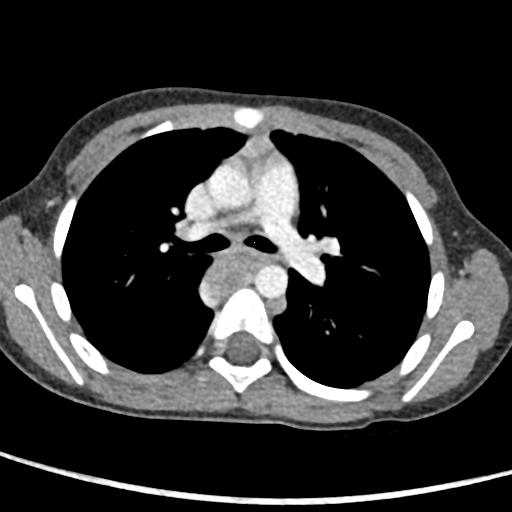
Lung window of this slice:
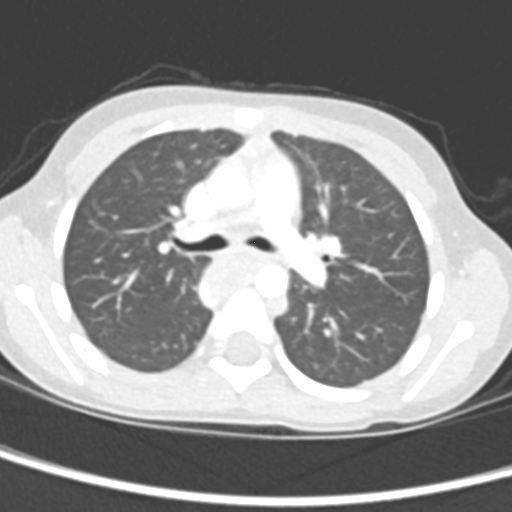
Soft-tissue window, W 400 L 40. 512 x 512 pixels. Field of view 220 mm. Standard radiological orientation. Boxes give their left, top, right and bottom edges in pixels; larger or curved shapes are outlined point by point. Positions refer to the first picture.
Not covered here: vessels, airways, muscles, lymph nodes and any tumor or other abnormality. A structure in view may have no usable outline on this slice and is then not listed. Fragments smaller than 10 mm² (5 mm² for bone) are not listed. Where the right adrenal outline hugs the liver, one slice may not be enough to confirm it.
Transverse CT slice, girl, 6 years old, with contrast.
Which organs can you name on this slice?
Vertebral canal, right lung, left lung, thymus and esophagus.
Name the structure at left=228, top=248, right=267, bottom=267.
Esophagus.
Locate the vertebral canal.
Outline (239, 331) (245, 331) (252, 334) (255, 337) (258, 345) (258, 351) (255, 357) (246, 363) (238, 363) (233, 361) (226, 352) (226, 343) (228, 338) (235, 332).
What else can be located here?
- Right lung: outline (216, 128) (240, 134) (243, 141) (232, 153) (221, 157) (209, 173) (187, 191) (181, 207) (168, 207) (174, 218) (171, 221) (173, 239) (161, 241) (157, 246) (160, 253) (166, 254) (172, 248) (178, 252) (181, 250) (176, 242) (195, 243) (214, 234) (227, 241) (220, 249) (183, 252) (190, 258) (199, 254) (210, 258) (193, 288) (201, 303) (211, 311) (211, 319) (193, 352) (174, 367) (154, 372) (132, 369) (111, 359) (89, 339) (70, 304) (64, 285) (63, 257) (74, 213) (92, 183) (131, 146) (166, 132) (203, 132); area 49.8 cm²
- Left lung: outline (278, 130) (294, 137) (306, 136) (340, 144) (364, 158) (404, 198) (427, 252) (429, 284) (425, 308) (409, 346) (386, 371) (350, 387) (327, 385) (303, 373) (288, 358) (274, 326) (275, 318) (288, 309) (291, 271) (313, 287) (323, 288) (329, 278) (327, 266) (346, 255) (336, 235) (325, 230) (319, 233) (309, 231) (305, 235) (300, 232) (300, 176) (294, 162) (272, 138) with a hole (326, 183) (330, 188) (328, 221) (325, 223) (317, 206) (325, 198) (323, 186) with a hole (357, 263) (375, 267) (382, 278) (362, 270) with a hole (325, 317) (332, 317) (338, 326) (338, 330) (329, 336) (323, 332) (329, 327) (329, 323) (323, 320); area 46.7 cm²
- Thymus: left=242, top=135, right=272, bottom=155
- Bone: outline (21, 284) (31, 288) (34, 294) (34, 299) (37, 308) (46, 325) (58, 345) (67, 356) (82, 379) (82, 382) (80, 384) (74, 379) (65, 364) (56, 353) (36, 315) (26, 304) (16, 297) (14, 290) (16, 286); left=51, top=283, right=70, bottom=320; outline (73, 199) (75, 201) (75, 204) (69, 222) (69, 226) (60, 253) (59, 255) (56, 255) (54, 250) (54, 234) (56, 226) (60, 215) (66, 207) (66, 205) (69, 201); outline (72, 334) (76, 334) (82, 337) (99, 353) (105, 363) (105, 367) (107, 370) (105, 373) (102, 373) (90, 367) (80, 357) (71, 342) (70, 336); left=146, top=121, right=172, bottom=135; outline (215, 357) (222, 358) (231, 366) (246, 368) (251, 367) (260, 359) (265, 358) (269, 362) (270, 369) (249, 383) (240, 392) (236, 390) (224, 376) (209, 364) (210, 361); outline (242, 289) (252, 290) (263, 304) (267, 322) (271, 330) (272, 337) (269, 342) (262, 341) (251, 332) (241, 329) (233, 331) (221, 339) (215, 336) (215, 329) (212, 326) (217, 316) (223, 310) (229, 299); left=234, top=109, right=261, bottom=127; outline (277, 346) (279, 346) (287, 361) (310, 380) (331, 388) (365, 391) (367, 392) (367, 395) (359, 400) (344, 401) (326, 399) (308, 393) (301, 389) (292, 380) (281, 364) (276, 353); outline (424, 335) (429, 336) (429, 343) (424, 354) (411, 370) (407, 373) (402, 374) (402, 364) (408, 351) (414, 343); outline (464, 320) (470, 322) (474, 327) (471, 335) (454, 345) (446, 353) (431, 375) (416, 393) (410, 399) (404, 400) (404, 396) (420, 380) (443, 349) (456, 326) (461, 321); left=407, top=193, right=432, bottom=243; left=427, top=273, right=443, bottom=317
- Body surface (skin): outline (172, 86) (350, 102) (384, 113) (416, 132) (437, 154) (467, 207) (510, 244) (510, 355) (474, 392) (442, 412) (412, 421) (342, 431) (158, 420) (111, 413) (47, 390) (2, 357) (1, 196) (30, 180) (70, 127) (92, 109) (131, 92)